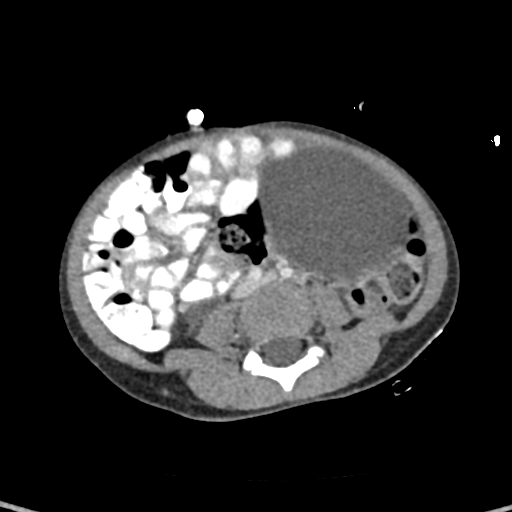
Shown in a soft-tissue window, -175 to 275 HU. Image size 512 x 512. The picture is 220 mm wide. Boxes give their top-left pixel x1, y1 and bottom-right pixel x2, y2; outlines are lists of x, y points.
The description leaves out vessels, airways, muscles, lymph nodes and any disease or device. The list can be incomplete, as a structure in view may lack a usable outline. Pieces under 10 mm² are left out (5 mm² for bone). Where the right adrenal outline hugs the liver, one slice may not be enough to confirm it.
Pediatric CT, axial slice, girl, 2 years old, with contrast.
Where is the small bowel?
Outline [244, 133, 288, 137, 299, 145, 282, 154, 269, 152, 261, 155, 254, 168, 256, 189, 248, 202, 236, 212, 219, 213, 209, 221, 212, 247, 239, 272, 237, 281, 227, 293, 201, 303, 180, 301, 173, 325, 166, 327, 156, 322, 151, 306, 136, 297, 113, 272, 114, 250, 110, 245, 92, 247, 88, 251, 86, 271, 82, 272, 81, 253, 92, 221, 109, 195, 137, 166, 174, 150].
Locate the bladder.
Outline [308, 144, 350, 150, 397, 183, 413, 202, 397, 257, 381, 271, 343, 288, 304, 276, 269, 243, 258, 163, 265, 156, 284, 156].
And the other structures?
Large bowel: outline [101, 247, 111, 250, 109, 263, 111, 274, 135, 300, 144, 302, 150, 308, 156, 326, 171, 332, 171, 340, 164, 349, 149, 353, 130, 345, 112, 333, 92, 309, 86, 295, 84, 278, 89, 271, 91, 252]; outline [256, 194, 260, 201, 267, 229, 269, 258, 263, 265, 253, 265, 241, 269, 215, 246, 211, 225, 216, 218, 222, 215, 241, 212]; outline [415, 213, 420, 220, 427, 244, 426, 273, 421, 290, 407, 304, 394, 304, 368, 317, 356, 316, 348, 305, 345, 292, 375, 274, 383, 273, 397, 261, 406, 243, 409, 218]
Bone: outline [314, 346, 320, 348, 323, 351, 322, 355, 318, 357, 318, 362, 314, 366, 302, 372, 295, 379, 289, 391, 286, 391, 278, 381, 263, 375, 253, 375, 249, 370, 244, 368, 244, 361, 250, 351, 255, 352, 262, 362, 268, 366, 286, 368, 304, 357, 308, 353, 308, 350]
Body surface (skin): outline [195, 118, 226, 126, 287, 120, 329, 128, 384, 153, 423, 187, 451, 232, 458, 258, 459, 281, 455, 304, 446, 324, 405, 368, 375, 386, 344, 397, 256, 417, 206, 421, 185, 417, 133, 397, 109, 380, 84, 355, 68, 330, 59, 297, 60, 259, 70, 226, 86, 198, 112, 170]